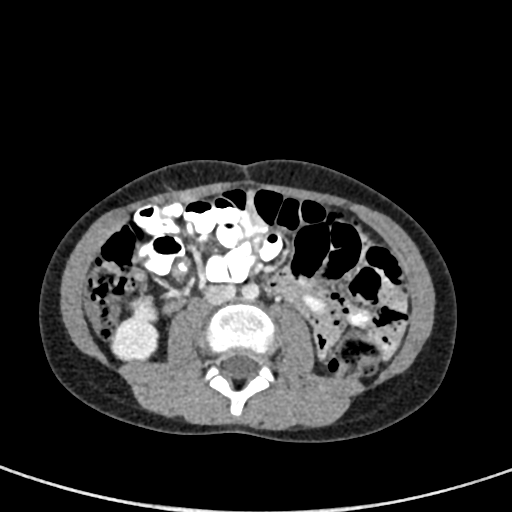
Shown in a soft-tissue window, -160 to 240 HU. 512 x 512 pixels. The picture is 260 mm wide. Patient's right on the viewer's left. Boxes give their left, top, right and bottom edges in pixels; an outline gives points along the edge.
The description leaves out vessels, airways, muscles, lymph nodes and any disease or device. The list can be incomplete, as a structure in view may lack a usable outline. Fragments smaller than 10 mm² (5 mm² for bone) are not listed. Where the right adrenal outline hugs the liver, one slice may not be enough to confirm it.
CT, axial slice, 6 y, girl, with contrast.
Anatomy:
Small intestine: outline (237, 186) (268, 187) (344, 212) (359, 223) (369, 240) (381, 242) (393, 252) (407, 277) (411, 303) (404, 333) (388, 361) (383, 360) (376, 342) (356, 325) (346, 329) (323, 361) (318, 358) (308, 321) (263, 283) (286, 263) (290, 250) (286, 239) (274, 260) (257, 261) (240, 284) (200, 282) (195, 271) (177, 283) (145, 267) (139, 255) (140, 247) (154, 234) (134, 218) (133, 214) (139, 207) (161, 199) (208, 196); 67.8 cm²
Large intestine: outline (132, 219) (141, 229) (152, 234) (138, 249) (138, 257) (147, 278) (122, 305) (111, 340) (103, 343) (84, 314) (83, 287) (86, 269) (102, 239) (117, 225); left=325, top=326, right=383, bottom=378; 18.7 cm²
Right kidney: left=112, top=296, right=158, bottom=360; 5.3 cm²
Bones: outline (264, 367) (266, 367) (269, 370) (273, 379) (271, 381) (268, 381) (267, 387) (257, 391) (245, 400) (241, 412) (238, 415) (235, 415) (231, 412) (231, 399) (210, 385) (210, 381) (212, 379) (211, 378) (206, 378) (208, 372) (212, 368) (215, 368) (218, 372) (216, 374) (221, 376) (228, 383) (232, 391) (240, 392) (260, 374) (260, 371); left=208, top=304, right=273, bottom=352
Skin surface: outline (190, 160) (237, 163) (299, 160) (318, 164) (369, 186) (420, 225) (445, 262) (456, 306) (455, 339) (449, 365) (441, 383) (426, 402) (403, 419) (367, 435) (338, 441) (289, 442) (237, 433) (174, 434) (139, 427) (90, 407) (59, 381) (46, 357) (39, 321) (42, 282) (57, 246) (74, 223) (109, 194) (148, 172)